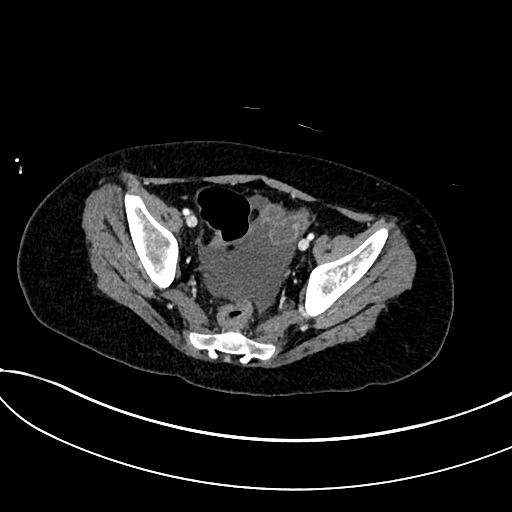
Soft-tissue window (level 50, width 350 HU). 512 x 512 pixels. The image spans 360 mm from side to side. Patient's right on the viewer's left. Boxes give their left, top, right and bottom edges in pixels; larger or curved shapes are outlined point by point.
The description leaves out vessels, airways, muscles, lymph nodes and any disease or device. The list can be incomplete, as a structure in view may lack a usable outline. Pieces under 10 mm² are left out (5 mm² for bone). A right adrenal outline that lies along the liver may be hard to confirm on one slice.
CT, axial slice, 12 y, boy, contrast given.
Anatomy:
Small intestine: left=259, top=202, right=310, bottom=245
Large intestine: outline (204, 185) (223, 186) (242, 194) (249, 200) (251, 206) (248, 217) (249, 231) (244, 238) (223, 247) (209, 245) (214, 237) (214, 230) (199, 217) (199, 208) (194, 199) (196, 191)
Rectum: left=217, top=301, right=252, bottom=330
Bones: outline (128, 195) (139, 197) (149, 214) (170, 232) (177, 243) (175, 273) (166, 287) (159, 286) (150, 278) (136, 251) (126, 212) (125, 198); outline (229, 332) (238, 333) (255, 343) (271, 345) (274, 349) (273, 352) (265, 359) (252, 357) (246, 362) (242, 362) (242, 354) (221, 351) (218, 349) (215, 351) (215, 356) (211, 357) (205, 348) (199, 348) (195, 346) (190, 339) (192, 334) (225, 334); outline (381, 229) (386, 230) (387, 236) (377, 256) (364, 274) (322, 312) (317, 315) (308, 314) (306, 312) (306, 290) (312, 271) (322, 264) (338, 260) (351, 253)
Skin surface: outline (190, 140) (236, 142) (323, 158) (376, 176) (414, 196) (428, 210) (441, 232) (453, 276) (451, 321) (435, 357) (412, 375) (387, 385) (290, 397) (235, 395) (202, 389) (175, 377) (128, 367) (43, 325) (28, 306) (17, 272) (22, 234) (38, 205) (65, 178) (101, 156) (133, 146)